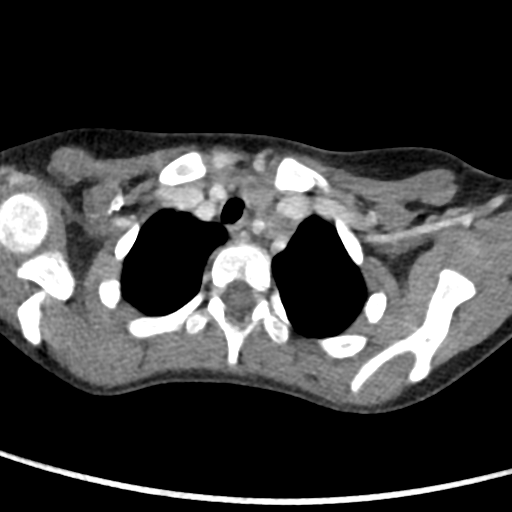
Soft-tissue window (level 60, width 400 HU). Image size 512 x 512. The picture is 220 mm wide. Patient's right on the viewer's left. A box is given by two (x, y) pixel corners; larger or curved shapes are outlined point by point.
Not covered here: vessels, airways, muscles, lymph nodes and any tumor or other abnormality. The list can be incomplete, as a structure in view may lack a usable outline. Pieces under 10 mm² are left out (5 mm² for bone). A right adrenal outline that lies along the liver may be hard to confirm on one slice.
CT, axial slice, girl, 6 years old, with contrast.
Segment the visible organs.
Right lung: outline (164, 210) (185, 214) (195, 222) (213, 224) (220, 228) (224, 239) (205, 258) (196, 292) (176, 309) (156, 314) (133, 303) (125, 295) (122, 281) (126, 258) (141, 230) (153, 216)
Vertebral canal: (224, 283)-(253, 313)
Esophagus: (230, 219)-(248, 238)
Thymus: (250, 189)-(272, 207)
Left lung: outline (309, 218) (316, 218) (335, 231) (363, 284) (361, 306) (353, 318) (332, 335) (309, 335) (295, 327) (282, 300) (272, 266) (274, 259) (287, 248) (301, 224)
Bone: (0, 194)-(47, 251); outline (55, 253) (60, 255) (73, 280) (72, 291) (65, 299) (58, 299) (47, 293) (45, 295) (39, 303) (40, 316) (38, 327) (40, 337) (37, 343) (33, 343) (24, 335) (17, 312) (18, 308) (26, 300) (44, 289) (31, 279) (19, 277) (17, 272) (29, 260) (43, 254); (99, 279)-(119, 307); (115, 224)-(138, 259); outline (198, 295) (201, 295) (201, 300) (190, 314) (199, 314) (207, 319) (203, 327) (197, 331) (192, 333) (189, 332) (186, 327) (185, 320) (176, 329) (155, 333) (148, 336) (136, 336) (130, 331) (130, 323) (134, 320) (140, 318) (160, 318) (167, 316) (182, 308); (159, 152)-(205, 185); outline (214, 294) (223, 304) (223, 316) (225, 321) (240, 332) (244, 331) (253, 322) (253, 311) (261, 300) (267, 302) (270, 314) (282, 324) (284, 323) (275, 313) (272, 304) (272, 297) (277, 294) (287, 319) (285, 325) (287, 330) (286, 339) (284, 341) (274, 340) (267, 331) (264, 320) (260, 318) (243, 337) (237, 351) (235, 362) (230, 363) (228, 360) (229, 352) (226, 335) (215, 318) (207, 310) (208, 304); (212, 243)-(269, 290); (275, 158)-(327, 192); (321, 335)-(365, 357); outline (337, 216) (345, 223) (347, 229) (359, 244) (362, 254) (362, 261) (360, 263) (357, 263) (352, 258) (338, 233) (336, 227); outline (445, 269) (452, 270) (470, 281) (475, 292) (454, 308) (448, 331) (431, 356) (427, 373) (418, 380) (410, 379) (410, 373) (416, 363) (416, 355) (406, 350) (384, 361) (354, 391) (352, 381) (366, 363) (396, 342) (407, 338) (423, 325) (439, 275); (365, 293)-(386, 322)
Body surface (skin): outline (92, 126) (158, 132) (268, 134) (336, 150) (426, 147) (452, 154) (485, 171) (510, 176) (510, 343) (431, 397) (381, 414) (345, 413) (281, 393) (227, 384) (166, 384) (120, 395) (96, 396) (58, 383) (1, 342) (0, 152) (1, 148) (61, 130)